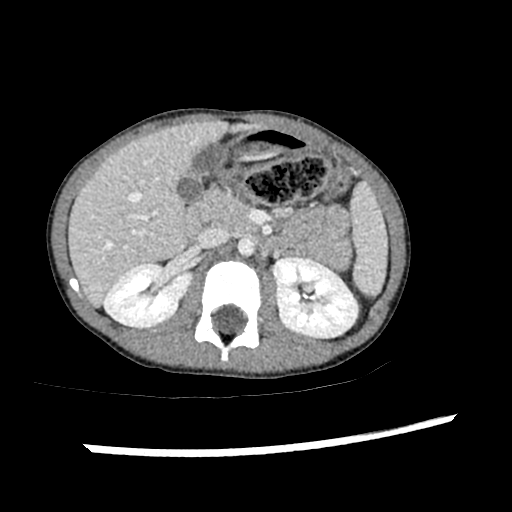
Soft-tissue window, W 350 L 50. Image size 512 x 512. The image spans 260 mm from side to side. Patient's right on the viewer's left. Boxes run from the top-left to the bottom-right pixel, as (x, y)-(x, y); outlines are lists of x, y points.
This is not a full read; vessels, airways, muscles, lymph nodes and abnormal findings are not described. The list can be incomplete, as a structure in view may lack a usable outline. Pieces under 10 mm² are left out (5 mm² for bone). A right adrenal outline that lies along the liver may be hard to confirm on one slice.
Axial CT image, female aged 5, with intravenous contrast.
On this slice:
[{"structure": "spinal canal", "location": ["outline (226, 305) (236, 306) (245, 315) (245, 325) (239, 331) (233, 333) (224, 333) (219, 331) (214, 326) (214, 314) (218, 309)"]},
{"structure": "liver", "location": ["outline (210, 121) (258, 124) (226, 132) (207, 142) (190, 156) (187, 170) (175, 178) (173, 192) (184, 206) (186, 243) (183, 249) (166, 259) (149, 260) (128, 267) (111, 283) (101, 303) (97, 307) (92, 306) (74, 271) (69, 251) (68, 222) (76, 197) (93, 173) (128, 143) (169, 126)"]},
{"structure": "gallbladder", "location": ["outline (213, 141) (218, 141) (221, 144) (222, 150) (219, 160) (211, 171) (201, 179) (203, 184) (202, 195) (190, 203) (185, 203) (176, 194) (176, 180) (181, 174) (190, 169) (192, 156) (205, 145)"]},
{"structure": "spleen", "location": ["outline (361, 179) (368, 184) (377, 200) (387, 233) (386, 268) (383, 284) (377, 296) (363, 293) (353, 279) (357, 249) (352, 238) (351, 199) (354, 188)"]},
{"structure": "stomach", "location": ["outline (258, 126) (273, 127) (289, 132) (319, 144) (338, 155) (351, 169) (352, 182) (348, 191) (339, 198) (334, 198) (328, 193) (330, 163) (323, 153) (309, 150) (289, 153) (280, 149) (271, 149) (242, 155) (236, 159) (237, 171) (235, 174) (231, 176) (212, 175) (222, 157) (224, 143) (230, 138)"]},
{"structure": "pancreas", "location": ["outline (224, 191) (250, 207) (250, 211) (247, 216) (259, 227) (258, 233) (252, 236) (237, 236) (221, 227) (208, 223) (212, 207)"]},
{"structure": "duodenum", "location": ["outline (212, 183) (218, 185) (221, 192) (213, 202) (209, 210) (207, 219) (200, 228) (194, 244) (191, 245) (186, 235) (184, 225) (185, 211) (188, 207) (198, 202) (203, 197) (208, 187)"]},
{"structure": "small intestine", "location": ["outline (327, 203) (339, 204) (346, 208) (350, 215) (353, 261) (343, 272) (337, 273) (320, 261) (307, 256) (270, 256) (262, 251) (253, 239) (259, 235) (270, 236) (274, 232) (271, 220) (290, 217) (301, 207)"]},
{"structure": "large intestine", "location": ["outline (304, 152) (321, 154) (329, 164) (327, 185) (312, 199) (295, 201) (279, 207) (263, 205) (239, 193) (224, 180) (238, 173) (239, 164) (279, 156) (299, 155)"]},
{"structure": "right kidney", "location": ["outline (148, 263) (161, 266) (160, 272) (147, 287) (152, 294) (157, 293) (172, 279) (184, 272) (191, 271) (193, 276) (175, 313) (170, 318) (149, 327) (131, 327) (111, 316) (105, 310) (103, 302) (113, 283) (124, 272)"]},
{"structure": "left kidney", "location": ["outline (288, 257) (311, 259) (328, 268) (345, 284) (358, 308) (357, 316) (347, 330) (333, 337) (322, 338) (305, 335) (282, 322) (275, 296) (273, 267) (279, 259)"]},
{"structure": "bones", "location": ["(70, 278)-(78, 290)", "outline (229, 261) (245, 264) (255, 272) (257, 277) (260, 301) (256, 313) (258, 344) (253, 348) (244, 345) (230, 346) (233, 340) (244, 331) (248, 317) (238, 305) (232, 302) (223, 303) (210, 312) (210, 320) (211, 328) (223, 347) (228, 348) (227, 359) (224, 360) (220, 347) (210, 341) (199, 342) (195, 338) (195, 333) (202, 316) (202, 295) (207, 273) (216, 264)"]},
{"structure": "skin surface", "location": ["outline (183, 108) (272, 110) (300, 116) (347, 141) (370, 159) (391, 182) (401, 201) (409, 229) (409, 268) (393, 314) (381, 333) (362, 351) (323, 371) (276, 379) (176, 373) (148, 367) (123, 356) (88, 330) (69, 310) (52, 274) (46, 240) (48, 216) (58, 188) (80, 159) (115, 134) (155, 114)"]}]